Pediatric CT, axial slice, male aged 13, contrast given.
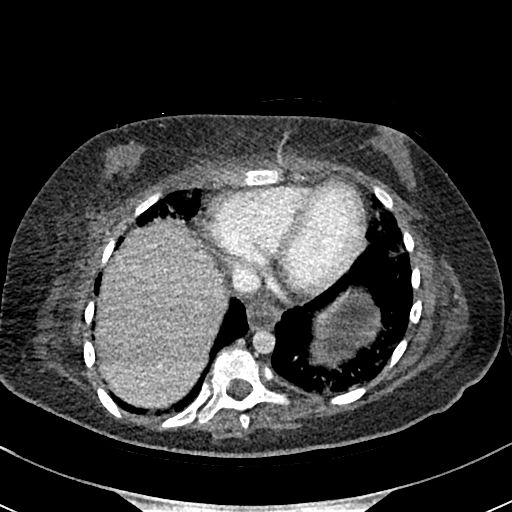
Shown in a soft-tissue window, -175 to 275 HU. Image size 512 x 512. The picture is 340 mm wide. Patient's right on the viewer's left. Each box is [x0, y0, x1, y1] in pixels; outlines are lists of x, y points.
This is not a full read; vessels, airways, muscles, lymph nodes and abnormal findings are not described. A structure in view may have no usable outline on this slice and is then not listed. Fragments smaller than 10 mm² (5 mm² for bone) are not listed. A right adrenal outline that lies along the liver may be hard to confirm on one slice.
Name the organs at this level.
Liver, right lung, heart, vertebral canal, esophagus and left lung.
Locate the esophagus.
At [247, 303, 276, 329]; area 2.8 cm².
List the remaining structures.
- Liver: outline 163,221 185,223 202,242 221,270 227,300 206,363 194,383 178,399 150,408 130,403 106,381 98,357 96,314 102,278 116,250 136,230; area 82.8 cm²
- Right lung: [122, 403, 133, 410]; outline 174,192 180,193 181,196 187,200 194,195 198,197 199,204 192,215 185,218 171,204 166,202 165,204 167,207 164,213 162,214 158,210 150,220 145,223 140,223 139,218 144,212 150,207 162,201 169,194; outline 196,386 198,386 196,393 188,401 185,400 183,402 183,405 178,408 176,406 178,403 180,401 184,401 185,398; outline 234,301 239,302 245,309 247,330 242,336 234,339 213,352 212,349 214,347 214,343 230,308 230,305; area 8.8 cm²
- Heart: outline 329,178 341,180 359,196 366,244 333,283 306,301 289,305 277,300 224,259 206,235 203,223 206,208 222,194 269,187 316,187; area 64.3 cm²
- Vertebral canal: [233, 382, 249, 396]
- Left lung: outline 382,212 395,219 401,233 401,249 409,258 412,301 405,332 373,378 342,391 307,391 282,377 272,367 275,326 284,312 311,302 350,270 367,248 367,233 with a hole 350,285 363,286 368,290 380,309 383,327 368,348 361,349 339,370 313,366 308,362 312,315; area 45.8 cm²
- Bone: [84, 342, 94, 367]; [85, 302, 93, 323]; outline 99,388 101,388 115,404 120,415 119,417 110,412 100,401 98,396; [102, 239, 114, 262]; [136, 196, 157, 214]; outline 205,383 209,390 209,394 195,410 195,416 193,419 183,425 164,427 162,424 166,420 182,412 195,401; outline 236,349 245,351 251,356 257,367 259,381 264,388 283,396 286,402 259,401 251,407 243,409 221,407 209,419 201,423 199,421 199,414 214,395 212,379 216,360 222,353 230,353 with a hole 233,377 245,379 253,387 251,393 241,401 232,399 225,392 229,380; [240, 415, 249, 427]; [245, 170, 272, 185]; outline 360,388 362,388 364,392 357,399 345,404 338,404 332,402 334,398 346,394 352,390; [375, 188, 391, 207]; [390, 340, 406, 366]; [404, 232, 413, 251]; [410, 301, 421, 322]; [412, 268, 420, 287]
- Body surface (skin): outline 182,114 322,116 380,124 411,137 449,177 487,237 499,271 503,299 510,312 510,349 502,350 482,377 450,407 407,429 344,447 278,457 199,457 136,447 89,431 19,398 0,383 0,296 10,247 24,214 55,170 89,139 131,122